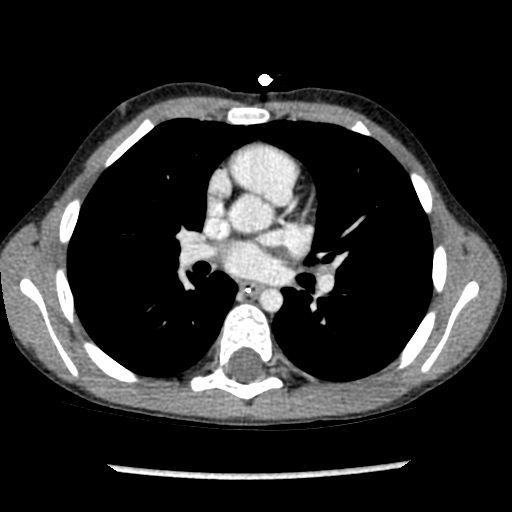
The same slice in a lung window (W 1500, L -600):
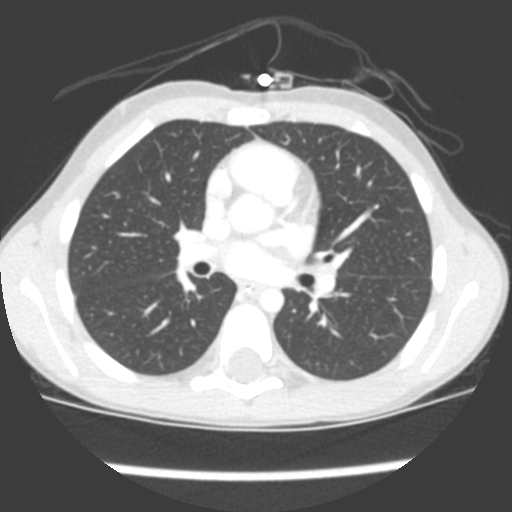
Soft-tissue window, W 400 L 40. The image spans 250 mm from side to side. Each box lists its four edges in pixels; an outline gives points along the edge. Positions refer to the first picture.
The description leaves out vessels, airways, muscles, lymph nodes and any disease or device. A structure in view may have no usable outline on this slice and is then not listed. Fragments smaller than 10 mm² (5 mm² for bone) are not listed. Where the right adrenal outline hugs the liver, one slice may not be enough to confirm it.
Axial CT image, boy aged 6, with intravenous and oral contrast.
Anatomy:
[{"structure": "vertebral canal", "location": ["left=228, top=349, right=261, bottom=385"]},
{"structure": "right lung", "location": ["outline (185, 119) (241, 126) (242, 131) (241, 144) (233, 148) (209, 175) (201, 227) (189, 229) (181, 223) (173, 235) (179, 245) (175, 274) (183, 290) (193, 292) (196, 286) (189, 276) (196, 276) (195, 264) (204, 262) (209, 266) (202, 276) (204, 278) (222, 272) (235, 283) (237, 290) (215, 338) (194, 363) (166, 375) (145, 375) (117, 361) (90, 336) (78, 314) (76, 296) (70, 286) (68, 248) (80, 211) (100, 177) (157, 126)"], "area": "area 69.5 cm²"},
{"structure": "left lung", "location": ["outline (282, 120) (332, 124) (374, 140) (403, 169) (427, 219) (431, 237) (431, 294) (425, 312) (397, 354) (376, 371) (362, 377) (335, 381) (313, 375) (284, 352) (274, 334) (274, 319) (284, 305) (283, 289) (302, 290) (310, 296) (308, 318) (318, 310) (320, 298) (347, 295) (343, 291) (333, 292) (336, 272) (351, 251) (349, 248) (339, 253) (332, 249) (316, 251) (313, 260) (308, 261) (320, 207) (314, 175) (299, 157) (259, 137) (255, 127) with a hole (366, 211) (370, 216) (339, 240) (340, 233)", "left=298, top=274, right=314, bottom=290"], "area": "area 65.0 cm²"},
{"structure": "heart", "location": ["outline (253, 141) (275, 146) (298, 159) (311, 175) (317, 198) (314, 232) (305, 258) (290, 274) (267, 282) (232, 275) (224, 270) (210, 253) (203, 232) (208, 185) (214, 172) (231, 153)"], "area": "area 30.3 cm²"},
{"structure": "esophagus", "location": ["left=237, top=280, right=258, bottom=300"]},
{"structure": "bone", "location": ["outline (23, 279) (28, 279) (35, 286) (41, 295) (51, 329) (63, 350) (74, 365) (77, 371) (75, 375) (69, 370) (60, 355) (50, 335) (43, 314) (38, 305) (21, 290) (20, 282)", "left=56, top=271, right=72, bottom=320", "left=59, top=201, right=79, bottom=240", "outline (87, 344) (96, 347) (126, 369) (131, 374) (133, 380) (128, 382) (119, 380) (108, 375) (90, 357) (85, 348)", "outline (145, 120) (148, 120) (152, 124) (152, 127) (115, 160) (108, 164) (106, 162) (111, 154)", "outline (217, 370) (221, 371) (224, 376) (229, 380) (233, 380) (239, 384) (247, 385) (254, 382) (261, 382) (270, 378) (277, 378) (281, 382) (281, 385) (277, 388) (270, 388) (257, 393) (250, 398) (238, 397) (229, 391) (218, 387) (196, 391) (192, 388) (191, 382) (194, 378) (209, 376)", "left=220, top=304, right=271, bottom=363", "left=228, top=108, right=267, bottom=123", "left=352, top=121, right=368, bottom=134", "outline (431, 313) (434, 316) (434, 321) (431, 331) (425, 343) (411, 362) (406, 366) (401, 367) (403, 353) (407, 344) (425, 317)", "left=412, top=175, right=432, bottom=210", "outline (472, 281) (474, 281) (478, 286) (478, 291) (476, 295) (466, 302) (460, 309) (453, 321) (445, 343) (442, 346) (436, 358) (426, 371) (422, 370) (422, 366) (442, 339) (448, 324) (449, 317) (460, 298) (464, 288)", "left=432, top=248, right=446, bottom=290"]},
{"structure": "body surface (skin)", "location": ["outline (176, 82) (207, 83) (234, 93) (265, 94) (308, 87) (344, 90) (375, 101) (398, 118) (420, 142) (455, 197) (490, 237) (509, 274) (510, 288) (501, 313) (473, 358) (434, 389) (383, 415) (359, 421) (320, 421) (257, 429) (182, 421) (105, 407) (67, 391) (34, 367) (18, 347) (1, 303) (1, 236) (43, 196) (83, 140) (109, 112) (133, 96)"]}]